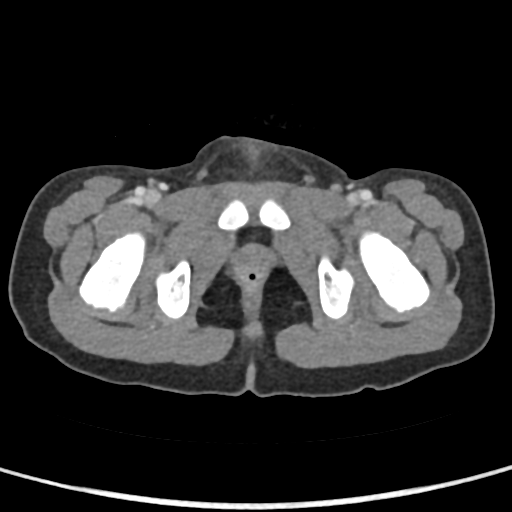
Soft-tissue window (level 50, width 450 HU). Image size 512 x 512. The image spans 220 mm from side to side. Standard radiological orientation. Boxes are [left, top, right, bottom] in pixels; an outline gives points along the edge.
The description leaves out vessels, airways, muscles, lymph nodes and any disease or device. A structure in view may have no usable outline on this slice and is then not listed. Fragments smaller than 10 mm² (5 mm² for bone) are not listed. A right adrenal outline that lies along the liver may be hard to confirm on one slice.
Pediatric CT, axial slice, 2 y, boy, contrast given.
Structures:
The rectum is at [242, 268, 260, 287]. The prostate is at [233, 245, 269, 266]. Right proximal femur: outline 131,231 144,233 146,251 143,266 129,292 125,307 110,313 105,308 94,309 87,306 81,300 78,292 84,276 106,246 117,237. Left proximal femur at outline 364,230 376,231 389,238 404,251 421,273 427,283 429,294 420,307 406,313 398,313 385,306 360,260 358,236. The other bones are at [156, 261, 190, 318]; [218, 200, 248, 229]; [259, 200, 289, 229]; [318, 258, 353, 318]. Outer skin contour at outline 231,134 254,135 290,144 353,174 393,168 415,169 437,174 458,186 477,212 489,255 494,319 484,345 459,363 394,387 338,396 306,397 184,394 118,384 76,371 34,344 22,330 12,309 9,273 22,221 39,190 54,177 86,166 155,168 175,165 210,142.